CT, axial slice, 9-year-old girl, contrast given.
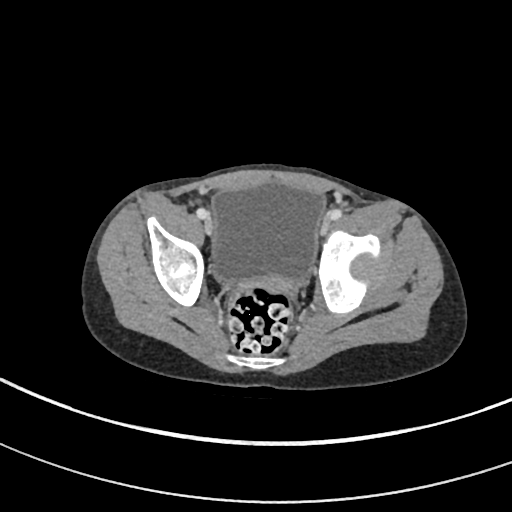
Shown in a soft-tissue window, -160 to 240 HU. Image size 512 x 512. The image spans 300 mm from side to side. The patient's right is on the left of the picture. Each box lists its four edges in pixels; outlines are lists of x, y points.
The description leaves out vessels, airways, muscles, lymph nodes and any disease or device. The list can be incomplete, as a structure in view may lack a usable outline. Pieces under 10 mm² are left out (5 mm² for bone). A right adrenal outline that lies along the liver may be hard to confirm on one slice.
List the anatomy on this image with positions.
Urinary bladder: outline (270, 179) (311, 188) (325, 198) (317, 227) (313, 266) (307, 276) (298, 281) (274, 277) (222, 281) (216, 277) (212, 263) (212, 195) (219, 190) (246, 187). The rectum is at outline (246, 286) (271, 288) (285, 292) (293, 299) (295, 314) (292, 325) (282, 350) (274, 356) (240, 354) (230, 342) (226, 326) (228, 299) (233, 290). The uterus and cervix are at left=255, top=280, right=289, bottom=290. Bones at outline (150, 217) (154, 217) (174, 237) (193, 244) (201, 255) (203, 262) (202, 281) (198, 296) (190, 306) (185, 306) (176, 301) (165, 290) (156, 275) (147, 224); outline (228, 356) (232, 356) (239, 362) (243, 362) (245, 364) (248, 364) (249, 362) (246, 359) (242, 358) (270, 358) (280, 359) (283, 361) (278, 364) (269, 364) (266, 367) (256, 368) (251, 367) (249, 365) (240, 365) (234, 361) (231, 361) (228, 358); outline (336, 231) (358, 237) (371, 234) (378, 239) (379, 243) (379, 250) (376, 255) (369, 251) (363, 251) (350, 261) (349, 274) (354, 280) (365, 285) (365, 292) (356, 307) (342, 313) (333, 312) (328, 307) (319, 277) (324, 244). The skin surface is at outline (249, 163) (312, 168) (395, 198) (417, 211) (445, 244) (462, 285) (467, 320) (465, 333) (454, 353) (439, 366) (406, 379) (367, 387) (304, 392) (229, 388) (170, 379) (134, 367) (101, 345) (84, 320) (81, 276) (92, 238) (106, 215) (125, 196) (147, 184).